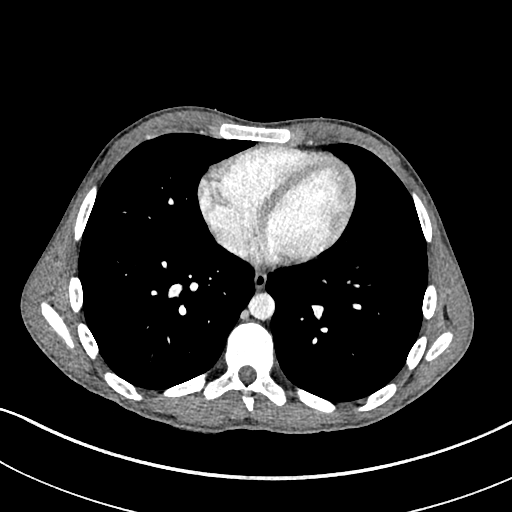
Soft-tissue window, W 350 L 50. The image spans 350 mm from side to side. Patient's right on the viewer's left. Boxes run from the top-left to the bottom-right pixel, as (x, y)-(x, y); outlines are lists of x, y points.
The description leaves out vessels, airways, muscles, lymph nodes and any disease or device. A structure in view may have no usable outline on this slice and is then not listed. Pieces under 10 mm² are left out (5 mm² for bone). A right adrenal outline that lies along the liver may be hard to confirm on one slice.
CT, axial slice, 16 y, boy, contrast given.
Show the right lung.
Outline (165, 134) (198, 134) (216, 140) (248, 140) (251, 143) (209, 164) (199, 177) (195, 194) (201, 217) (215, 242) (253, 269) (253, 292) (229, 330) (219, 356) (208, 369) (180, 383) (154, 389) (127, 381) (102, 356) (84, 314) (84, 291) (78, 267) (82, 235) (104, 181) (137, 146) with a hole (163, 259) (168, 263) (166, 270) (160, 263) with a hole (190, 281) (199, 284) (194, 292) (187, 287) with a hole (178, 282) (184, 285) (180, 296) (168, 298) (168, 287) with a hole (181, 303) (187, 310) (184, 316) (177, 312).
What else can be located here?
- Heart: outline (260, 143) (327, 150) (346, 164) (353, 175) (355, 201) (343, 230) (330, 246) (302, 262) (272, 268) (252, 265) (215, 239) (200, 209) (198, 186) (207, 170) (217, 162)
- Vertebral canal: (238, 365)-(256, 383)
- Esophagus: (255, 271)-(266, 290)
- Left lung: outline (333, 144) (351, 144) (367, 150) (399, 179) (413, 201) (427, 257) (421, 324) (404, 363) (383, 386) (368, 395) (347, 401) (334, 401) (311, 393) (286, 376) (276, 355) (270, 326) (276, 302) (266, 289) (269, 274) (276, 270) (319, 264) (322, 255) (339, 240) (350, 221) (356, 205) (356, 178) (350, 166) (330, 149) with a hole (354, 302) (360, 303) (362, 308) (353, 309) (351, 304) with a hole (313, 303) (324, 307) (319, 320) (311, 310)
- Bone: outline (43, 303) (47, 304) (62, 320) (73, 344) (72, 347) (70, 347) (66, 343) (64, 338) (55, 330) (43, 315); (69, 278)-(82, 311); outline (93, 188) (95, 189) (93, 204) (87, 217) (87, 220) (85, 222) (83, 230) (80, 236) (76, 239) (74, 229) (78, 212) (85, 197); outline (80, 324) (83, 324) (89, 330) (97, 345) (97, 352) (93, 358) (87, 353) (79, 338) (78, 326); outline (107, 373) (114, 374) (129, 383) (134, 388) (136, 393) (140, 396) (140, 399) (132, 399) (117, 392) (106, 381) (105, 375); outline (201, 375) (204, 376) (204, 383) (199, 390) (181, 396) (167, 396) (164, 394) (168, 389); outline (241, 324) (256, 324) (270, 336) (272, 363) (268, 374) (283, 392) (285, 401) (281, 405) (276, 404) (261, 392) (248, 389) (229, 389) (211, 399) (208, 399) (204, 394) (206, 387) (227, 371) (228, 340) (232, 332) with a hole (248, 364) (255, 369) (257, 376) (255, 381) (246, 388) (240, 381) (237, 372) (241, 366); (220, 124)-(289, 142); (243, 396)-(253, 410); outline (300, 390) (303, 390) (329, 402) (334, 408) (330, 412) (323, 412) (307, 405) (300, 398) (298, 393); outline (390, 384) (393, 384) (395, 386) (395, 391) (388, 399) (374, 408) (368, 410) (360, 409) (367, 403) (368, 398) (372, 394); outline (422, 337) (426, 339) (425, 348) (419, 361) (411, 369) (407, 363) (408, 354) (414, 344); outline (414, 194) (423, 205) (430, 221) (432, 233) (431, 239) (429, 241) (426, 239) (422, 229) (414, 201); (422, 286)-(436, 318); outline (447, 332) (450, 333) (452, 336) (447, 346) (434, 358) (430, 360) (426, 359) (426, 355) (434, 342) (442, 334)
- Body surface (skin): outline (178, 106) (211, 108) (252, 122) (298, 118) (344, 120) (375, 132) (395, 147) (429, 194) (469, 294) (473, 330) (460, 359) (416, 399) (374, 423) (356, 429) (305, 434) (253, 429) (200, 433) (179, 429) (116, 405) (86, 389) (57, 367) (34, 341) (22, 317) (21, 297) (28, 277) (104, 147) (123, 129) (144, 116)